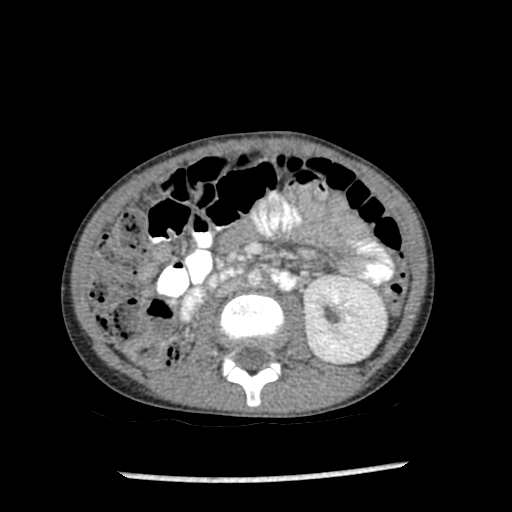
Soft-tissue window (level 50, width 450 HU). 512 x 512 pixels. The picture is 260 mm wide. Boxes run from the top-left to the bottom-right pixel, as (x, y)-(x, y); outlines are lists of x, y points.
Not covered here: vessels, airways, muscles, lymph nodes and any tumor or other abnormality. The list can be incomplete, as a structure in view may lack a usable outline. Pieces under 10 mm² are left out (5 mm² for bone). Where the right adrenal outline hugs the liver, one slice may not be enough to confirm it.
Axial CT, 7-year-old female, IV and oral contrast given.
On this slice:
Duodenum at outline (237, 266) (243, 266) (243, 271) (219, 285) (211, 293) (189, 322) (180, 321) (179, 315) (182, 302) (187, 292) (193, 286) (203, 286) (214, 272). The small intestine is at outline (252, 148) (271, 152) (271, 162) (280, 174) (309, 170) (323, 180) (326, 188) (340, 193) (347, 209) (356, 214) (369, 228) (372, 238) (392, 257) (393, 278) (373, 286) (342, 273) (336, 269) (335, 251) (309, 237) (251, 241) (216, 255) (215, 267) (204, 283) (190, 285) (184, 293) (178, 309) (177, 331) (166, 340) (153, 338) (143, 315) (145, 291) (140, 273) (141, 265) (150, 253) (151, 240) (146, 213) (139, 207) (137, 199) (190, 158) (205, 153); outline (265, 264) (282, 268) (300, 276) (303, 279) (302, 284) (292, 291) (283, 292) (279, 290) (264, 267). Large intestine: outline (127, 208) (135, 208) (144, 214) (149, 240) (148, 254) (139, 265) (143, 291) (141, 314) (146, 331) (155, 341) (166, 342) (181, 335) (191, 340) (186, 358) (167, 369) (145, 369) (118, 354) (98, 330) (88, 302) (86, 276) (92, 245) (97, 236); outline (281, 152) (327, 156) (346, 164) (362, 178) (398, 221) (405, 236) (409, 256) (408, 286) (399, 317) (396, 318) (391, 313) (380, 291) (384, 284) (396, 277) (393, 255) (374, 237) (371, 228) (358, 214) (348, 207) (344, 194) (328, 187) (322, 175) (307, 168) (291, 172) (279, 171) (273, 158). The left kidney is at outline (330, 274) (364, 282) (379, 295) (387, 310) (387, 326) (379, 343) (367, 357) (355, 363) (323, 361) (311, 352) (306, 340) (304, 292) (312, 280). Bones: (220, 294)-(283, 338); outline (226, 358) (229, 358) (237, 367) (245, 371) (251, 377) (255, 376) (263, 369) (268, 368) (272, 363) (279, 364) (280, 372) (277, 378) (273, 381) (266, 383) (261, 388) (259, 393) (259, 404) (256, 406) (248, 405) (247, 395) (243, 387) (238, 383) (230, 381) (227, 376) (224, 375) (223, 365). The skin surface is at outline (254, 131) (298, 132) (329, 142) (373, 164) (406, 192) (425, 223) (434, 262) (433, 299) (423, 333) (407, 361) (389, 381) (362, 400) (327, 413) (294, 418) (227, 417) (171, 411) (130, 399) (93, 374) (68, 335) (62, 314) (61, 286) (66, 256) (74, 235) (101, 195) (146, 160) (203, 138).